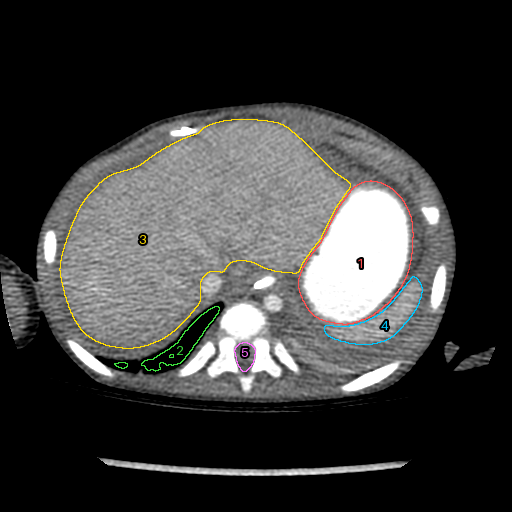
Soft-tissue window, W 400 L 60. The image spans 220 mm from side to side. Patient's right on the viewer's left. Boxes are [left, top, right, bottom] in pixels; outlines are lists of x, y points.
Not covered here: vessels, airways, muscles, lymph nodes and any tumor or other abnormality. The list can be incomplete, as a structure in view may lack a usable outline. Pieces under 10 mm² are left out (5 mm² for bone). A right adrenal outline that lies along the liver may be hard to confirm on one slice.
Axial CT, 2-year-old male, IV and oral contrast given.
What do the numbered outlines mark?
1: stomach
2: right lung
3: liver
4: spleen
5: spinal canal
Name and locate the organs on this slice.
Spinal canal: [234, 342, 255, 371]
Right lung: [114, 362, 127, 368]; outline 214,306 219,307 218,313 180,363 166,365 161,362 159,364 160,369 155,371 152,369 147,370 143,365 141,365 144,360 152,359 176,343 184,331 201,314
Esophagus: [252, 275, 277, 289]
Liver: outline 231,119 283,124 350,183 321,238 296,273 274,271 245,260 231,262 222,272 208,272 200,282 198,305 174,331 158,341 133,348 95,341 74,320 59,270 64,244 80,205 107,176 139,165 166,146 197,133 209,124
Spleen: outline 412,276 418,279 422,287 419,303 409,319 390,338 372,344 355,344 334,339 325,333 325,325 348,326 375,316 394,299
Stomach: outline 370,180 392,188 402,198 411,216 412,253 407,275 390,301 373,315 347,324 319,319 302,300 298,288 300,272 350,190
Skeleton: [44, 231, 56, 262]; outline 69,340 78,344 93,356 110,372 111,375 100,373 82,361 71,348 68,342; [181, 342, 214, 375]; outline 242,303 249,304 257,309 264,317 265,322 256,333 247,339 235,340 233,353 237,371 225,370 211,376 208,369 219,357 219,342 230,335 221,326 222,318 229,309; [241, 377, 252, 390]; outline 256,338 262,338 267,341 269,346 269,356 279,368 279,375 275,376 265,369 254,372 252,371 252,366 255,361 256,353 256,348 253,342; [275, 343, 297, 371]; outline 396,362 398,363 396,368 387,376 375,383 360,389 350,391 342,388 343,386 368,372 371,372 378,368; [422, 207, 438, 223]; [431, 266, 445, 308]
Outer skin contour: outline 258,102 309,104 357,120 413,156 437,185 453,228 455,269 439,333 407,374 388,391 368,400 186,400 132,395 123,389 96,385 55,341 43,321 32,341 19,347 6,311 0,272 1,255 30,276 36,272 35,251 42,222 68,178 95,154 158,120 206,108